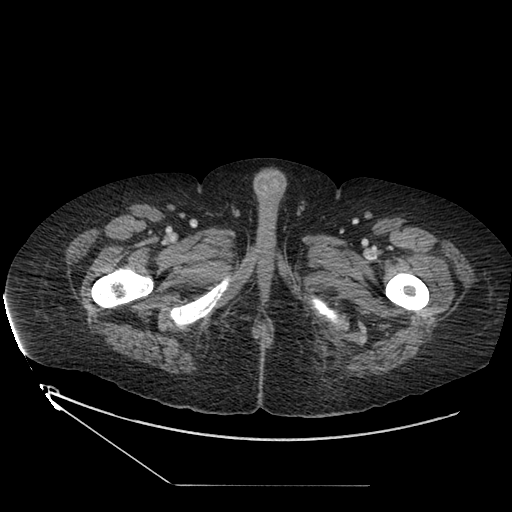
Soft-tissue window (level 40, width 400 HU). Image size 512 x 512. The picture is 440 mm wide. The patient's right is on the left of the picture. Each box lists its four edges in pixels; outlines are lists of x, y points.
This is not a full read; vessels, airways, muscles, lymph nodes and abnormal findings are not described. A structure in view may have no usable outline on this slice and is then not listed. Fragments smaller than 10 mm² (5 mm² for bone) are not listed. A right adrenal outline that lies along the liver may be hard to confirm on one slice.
Axial CT image, 16 y, boy, IV and oral contrast given.
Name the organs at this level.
Right proximal femur and left proximal femur.
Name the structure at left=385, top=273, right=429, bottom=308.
Left proximal femur.
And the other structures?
Right proximal femur: left=91, top=270, right=152, bottom=306
Other bones: outline (225, 279) (227, 280) (226, 288) (221, 293) (214, 306) (204, 316) (183, 325) (178, 325) (174, 321) (170, 315) (170, 312) (173, 308) (183, 306) (195, 301) (205, 295); left=316, top=301, right=333, bottom=317
Outer skin contour: outline (249, 158) (297, 162) (338, 183) (353, 178) (375, 178) (416, 188) (453, 202) (484, 224) (511, 254) (509, 295) (487, 362) (464, 377) (424, 393) (358, 413) (333, 417) (284, 417) (265, 411) (217, 415) (170, 407) (126, 391) (91, 373) (47, 367) (24, 355) (12, 331) (2, 291) (14, 257) (43, 220) (70, 200) (110, 182) (158, 172) (179, 172) (201, 178) (224, 164)